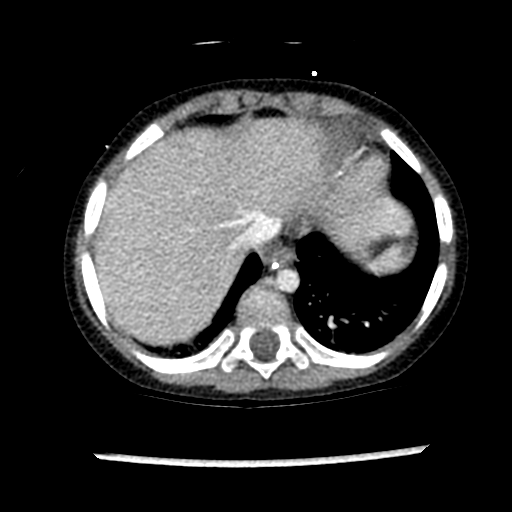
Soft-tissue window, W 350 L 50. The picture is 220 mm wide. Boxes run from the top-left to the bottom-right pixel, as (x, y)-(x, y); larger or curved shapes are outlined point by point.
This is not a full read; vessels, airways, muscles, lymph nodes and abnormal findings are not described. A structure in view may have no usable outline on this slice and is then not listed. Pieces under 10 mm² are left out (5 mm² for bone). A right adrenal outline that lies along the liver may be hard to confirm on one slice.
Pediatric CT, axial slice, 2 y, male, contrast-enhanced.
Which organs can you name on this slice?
Spinal canal, right lung, left lung, heart, esophagus, liver and spleen.
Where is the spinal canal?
Outline (261, 330) (271, 332) (279, 340) (279, 345) (276, 349) (271, 354) (265, 356) (255, 354) (251, 348) (251, 339) (256, 333).
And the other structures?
- Right lung: outline (253, 254) (259, 260) (259, 275) (253, 282) (247, 285) (237, 296) (233, 303) (233, 309) (228, 321) (220, 329) (217, 330) (214, 327) (215, 318) (234, 285) (242, 266) (248, 257)
- Left lung: outline (394, 155) (417, 175) (433, 209) (437, 255) (427, 290) (413, 316) (389, 333) (376, 333) (371, 320) (361, 313) (372, 308) (376, 320) (384, 325) (390, 321) (391, 312) (377, 303) (362, 301) (350, 311) (318, 313) (317, 317) (324, 326) (316, 327) (314, 335) (303, 323) (294, 303) (302, 284) (308, 288) (313, 285) (303, 278) (298, 266) (302, 261) (298, 247) (303, 241) (318, 244) (320, 250) (312, 250) (311, 253) (322, 260) (321, 265) (331, 280) (342, 280) (344, 299) (352, 295) (362, 280) (386, 282) (404, 276) (418, 258) (424, 228) (416, 209) (395, 191); (359, 327)-(370, 339)
- Heart: outline (322, 122) (341, 124) (359, 133) (374, 143) (389, 162) (389, 176) (381, 191) (370, 202) (353, 211) (334, 212) (322, 199) (316, 139) (318, 126)
- Esophagus: (267, 258)-(283, 272)
- Liver: outline (276, 118) (302, 118) (316, 123) (317, 183) (321, 202) (327, 210) (337, 215) (348, 215) (378, 198) (393, 198) (411, 216) (411, 230) (405, 237) (374, 239) (368, 247) (353, 253) (337, 243) (309, 216) (288, 216) (276, 234) (247, 251) (212, 317) (200, 331) (168, 345) (151, 344) (135, 337) (113, 317) (100, 283) (95, 257) (98, 228) (116, 181) (143, 153) (175, 130) (220, 128) (235, 122)
- Spleen: outline (395, 243) (401, 245) (404, 254) (410, 260) (409, 263) (403, 269) (396, 273) (383, 275) (373, 274) (368, 269) (367, 265) (382, 251)
- Bones: outline (85, 254) (87, 254) (91, 260) (98, 281) (97, 282) (102, 294) (105, 314) (104, 324) (96, 313) (84, 284) (82, 273) (82, 256); outline (102, 182) (105, 184) (106, 188) (104, 203) (96, 226) (90, 233) (87, 234) (84, 226) (87, 205) (92, 193) (96, 187); (126, 124)-(163, 158); outline (226, 330) (229, 330) (232, 333) (233, 340) (223, 352) (217, 363) (211, 367) (191, 372) (165, 373) (150, 367) (136, 354) (137, 352) (145, 356) (160, 359) (182, 359) (191, 357) (207, 349); outline (281, 325) (287, 329) (291, 344) (307, 359) (308, 363) (306, 367) (300, 368) (289, 357) (286, 357) (270, 372) (267, 377) (265, 377) (245, 359) (234, 357) (225, 363) (227, 366) (231, 366) (230, 370) (224, 370) (222, 363) (238, 345) (240, 341) (240, 334) (245, 328) (253, 329) (248, 341) (249, 349) (252, 353) (250, 361) (258, 364) (270, 364) (276, 362) (276, 354) (280, 347) (280, 337) (273, 328); outline (300, 327) (320, 345) (335, 352) (355, 356) (372, 356) (383, 352) (385, 354) (375, 363) (361, 368) (338, 367) (315, 362) (306, 349) (296, 339) (296, 331); outline (386, 129) (391, 132) (412, 153) (419, 164) (419, 171) (412, 167) (390, 146) (381, 134) (382, 131); outline (441, 265) (444, 265) (446, 270) (446, 277) (443, 286) (437, 300) (428, 315) (420, 324) (418, 324) (424, 313) (424, 302) (430, 289) (430, 286) (436, 271); outline (438, 196) (440, 196) (445, 201) (450, 213) (452, 234) (449, 241) (445, 241) (440, 237) (435, 209) (435, 199)
- Skin surface: outline (270, 77) (319, 79) (354, 86) (392, 106) (418, 131) (453, 182) (465, 216) (467, 272) (457, 308) (438, 339) (414, 364) (398, 376) (369, 387) (283, 401) (214, 401) (140, 387) (119, 375) (94, 351) (79, 330) (68, 304) (63, 278) (64, 241) (78, 191) (114, 136) (152, 102) (201, 84)